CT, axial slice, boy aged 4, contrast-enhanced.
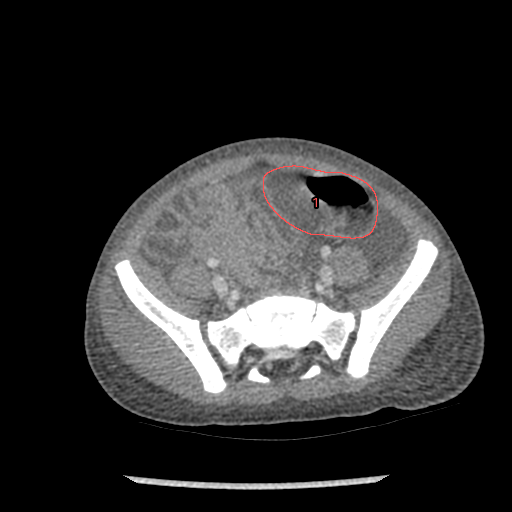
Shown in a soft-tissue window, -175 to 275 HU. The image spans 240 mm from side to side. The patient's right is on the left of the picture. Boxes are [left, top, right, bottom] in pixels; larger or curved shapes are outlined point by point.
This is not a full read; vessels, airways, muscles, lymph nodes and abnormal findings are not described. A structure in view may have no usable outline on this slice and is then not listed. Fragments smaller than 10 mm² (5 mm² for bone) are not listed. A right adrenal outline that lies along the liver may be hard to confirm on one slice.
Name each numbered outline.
1: large intestine
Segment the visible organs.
| Label | Position |
|---|---|
| Large intestine | outline 292,165 342,172 366,182 377,200 372,231 355,238 310,234 281,218 264,196 263,177 273,169 |
| Bones | outline 123,260 129,261 138,279 157,299 174,311 199,322 201,338 226,384 221,391 213,393 204,389 203,382 188,357 128,297 115,268; outline 273,295 298,296 317,304 320,302 336,312 351,312 354,327 347,335 339,357 332,359 317,340 299,347 297,356 270,359 265,358 269,353 266,349 249,343 239,353 235,364 228,363 208,337 208,322 224,320 239,309; [248, 368, 269, 382]; [302, 365, 320, 378]; outline 421,239 431,242 437,249 435,259 421,283 380,338 370,358 367,372 361,377 353,377 347,368 352,348 357,339 361,311 375,305 396,285 410,265 418,241 |
| Skin surface | outline 266,137 311,140 348,152 398,180 435,215 461,259 483,323 481,362 461,392 429,407 390,409 358,417 259,426 183,426 134,414 115,402 103,389 87,358 84,319 90,281 115,225 138,196 180,164 225,144 |